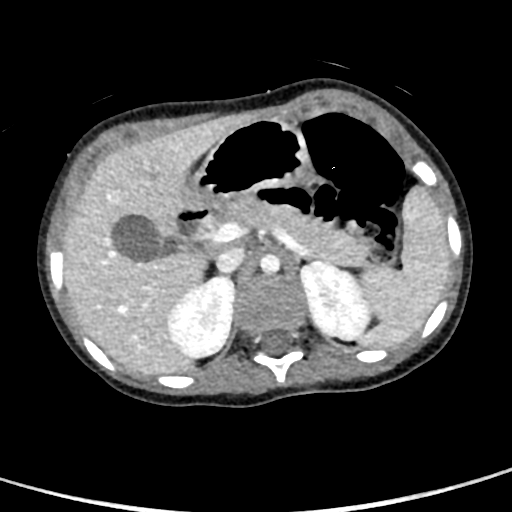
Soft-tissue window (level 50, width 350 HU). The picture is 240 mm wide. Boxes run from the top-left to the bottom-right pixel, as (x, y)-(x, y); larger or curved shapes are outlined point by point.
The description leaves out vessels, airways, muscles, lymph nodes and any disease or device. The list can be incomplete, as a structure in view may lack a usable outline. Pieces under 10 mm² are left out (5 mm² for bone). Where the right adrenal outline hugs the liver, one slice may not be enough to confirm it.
CT, axial slice, 2 y, male, with contrast.
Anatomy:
| Label | Position |
|---|---|
| Vertebral canal | (261, 328)-(292, 356) |
| Liver | outline (235, 116) (244, 119) (221, 134) (187, 172) (172, 235) (163, 235) (153, 216) (137, 209) (121, 212) (109, 223) (107, 237) (112, 249) (131, 264) (150, 266) (183, 255) (197, 258) (205, 266) (203, 278) (175, 300) (164, 322) (169, 341) (193, 360) (192, 365) (175, 373) (148, 372) (130, 367) (110, 355) (85, 330) (68, 294) (64, 247) (76, 204) (97, 166) (114, 150) |
| Gallbladder | outline (131, 211) (149, 215) (163, 237) (179, 238) (182, 242) (182, 250) (175, 255) (149, 264) (134, 263) (119, 255) (110, 241) (109, 229) (112, 222) (119, 215) |
| Spleen | outline (416, 185) (431, 196) (441, 215) (449, 254) (447, 276) (435, 305) (415, 332) (393, 347) (365, 348) (358, 340) (373, 329) (379, 319) (366, 296) (361, 275) (373, 265) (402, 270) (403, 205) (406, 195) |
| Stomach | outline (265, 117) (284, 120) (296, 130) (304, 154) (301, 174) (292, 180) (263, 183) (220, 203) (194, 205) (186, 202) (182, 198) (186, 179) (212, 145) (236, 126) |
| Pancreas | outline (240, 198) (249, 198) (285, 210) (305, 218) (326, 231) (354, 240) (362, 249) (360, 261) (355, 266) (349, 266) (334, 263) (315, 255) (271, 220) (258, 227) (243, 223) (235, 218) (229, 210) (229, 205) |
| Duodenum | (176, 203)-(212, 238) |
| Small bowel | outline (305, 171) (334, 188) (337, 231) (325, 229) (297, 213) (258, 201) (248, 195) (250, 191) (265, 184) (294, 181) |
| Large bowel | outline (325, 108) (346, 109) (363, 116) (391, 140) (406, 160) (408, 179) (401, 201) (402, 246) (398, 269) (364, 261) (362, 245) (339, 227) (336, 188) (306, 166) (302, 138) (292, 121) |
| Right kidney | outline (215, 276) (227, 277) (234, 285) (229, 332) (223, 346) (215, 354) (201, 358) (192, 357) (183, 353) (169, 338) (166, 328) (167, 317) (180, 297) |
| Left kidney | outline (314, 261) (327, 262) (347, 272) (357, 281) (369, 306) (371, 320) (356, 339) (346, 341) (332, 337) (324, 333) (315, 323) (300, 275) (301, 268) |
| Bone | (50, 252)-(62, 287); (84, 339)-(113, 369); (159, 376)-(192, 388); outline (294, 351) (299, 351) (302, 355) (298, 360) (293, 361) (288, 366) (285, 371) (283, 381) (279, 381) (274, 372) (267, 365) (262, 364) (254, 359) (256, 356) (260, 354) (270, 358) (280, 359); (357, 350)-(385, 362); (413, 162)-(435, 184); (423, 302)-(446, 336); (448, 218)-(460, 254) |
| Body surface (skin) | outline (308, 78) (344, 80) (390, 102) (435, 145) (449, 165) (465, 201) (473, 242) (469, 290) (455, 330) (447, 342) (416, 369) (394, 381) (362, 391) (317, 392) (251, 407) (210, 407) (203, 404) (174, 407) (142, 401) (115, 389) (87, 367) (68, 346) (48, 310) (38, 277) (36, 244) (40, 220) (69, 152) (93, 126) (132, 108) (176, 100) (246, 96) |